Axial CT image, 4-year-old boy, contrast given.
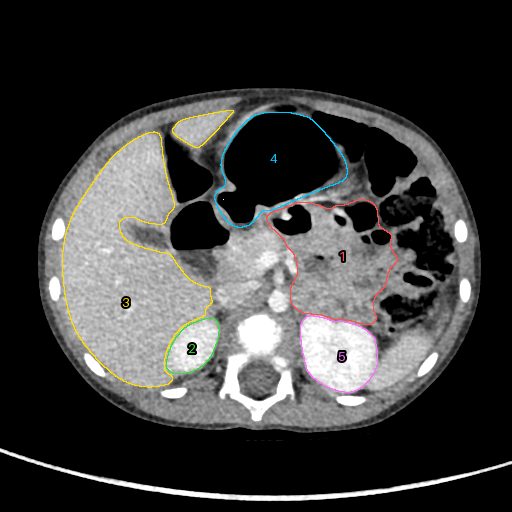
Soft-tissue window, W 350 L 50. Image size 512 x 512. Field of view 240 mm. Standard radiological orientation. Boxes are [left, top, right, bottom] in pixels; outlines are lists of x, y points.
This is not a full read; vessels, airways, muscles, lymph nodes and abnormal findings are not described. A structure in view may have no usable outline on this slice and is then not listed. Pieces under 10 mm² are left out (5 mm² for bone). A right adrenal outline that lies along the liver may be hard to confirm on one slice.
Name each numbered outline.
1: small bowel
2: right kidney
3: liver
4: stomach
5: left kidney
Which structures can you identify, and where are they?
Liver: outline 153,131 161,137 174,207 162,224 125,217 119,222 120,231 134,244 169,253 191,280 210,288 212,302 205,315 185,324 171,340 165,354 164,369 172,380 168,384 147,387 128,383 111,373 76,333 64,294 62,251 70,218 101,169 127,143; outline 225,110 233,110 233,112 219,128 199,147 194,147 188,144 172,132 172,128 175,124 182,119
Gallbladder: [121, 219, 169, 250]
Large bowel: [163, 134, 214, 203]; [268, 103, 301, 112]; outline 312,108 368,122 393,133 419,156 420,169 432,179 447,213 456,265 442,290 436,311 424,326 392,337 384,334 382,318 374,303 387,288 390,272 399,261 392,246 393,234 380,222 378,205 367,190 363,169 347,162 336,142 309,114
Right kidney: [166, 318, 219, 373]
Duodenum: outline 199,198 210,200 231,229 231,238 221,251 219,278 207,284 194,280 181,267 172,250 169,235 169,224 178,208
Right adrenal: [207, 305, 221, 313]
Stomach: outline 263,112 291,112 312,119 342,154 347,174 338,183 275,209 263,210 249,225 237,227 224,218 214,199 216,191 225,184 221,158 239,127 253,115
Pancreas: outline 260,230 269,230 275,233 280,238 281,248 276,249 271,247 264,250 260,254 259,258 265,271 258,275 248,277 237,271 226,262 224,258 224,251 234,242
Vertebral canal: [241, 362, 276, 392]
Small bowel: outline 358,199 375,205 378,223 391,234 390,246 397,257 387,274 385,286 374,298 375,321 363,324 297,310 290,301 290,287 297,274 296,261 284,240 268,224 267,215 296,202 331,208
Left kidney: outline 309,315 356,324 374,337 377,365 373,375 362,387 350,392 338,391 323,385 309,374 300,339 300,324
Spleen: outline 444,304 447,304 450,309 449,317 422,360 394,383 378,390 369,390 367,385 376,373 384,351 393,345 397,338 404,333 431,331 436,325
Bone: [49, 277, 60, 300]; [52, 219, 64, 239]; [84, 354, 104, 375]; [162, 387, 186, 398]; outline 261,314 266,315 275,323 276,327 280,328 279,340 268,353 251,353 238,368 239,392 254,401 263,401 277,392 282,372 288,371 292,394 286,394 282,399 268,407 260,419 254,420 251,411 246,406 231,397 229,393 221,397 220,392 225,383 229,357 247,352 240,340 238,327 246,319; [274, 357, 285, 369]; [337, 395, 364, 405]; [418, 353, 437, 375]; [454, 220, 467, 241]; [460, 279, 470, 301]
Body surface (skin): outline 235,88 316,90 391,111 412,122 438,145 468,198 477,226 481,258 479,296 472,321 458,350 438,377 409,404 378,423 325,433 208,431 153,423 124,411 99,394 71,364 50,329 38,285 38,240 50,200 69,169 106,128 134,110 179,96